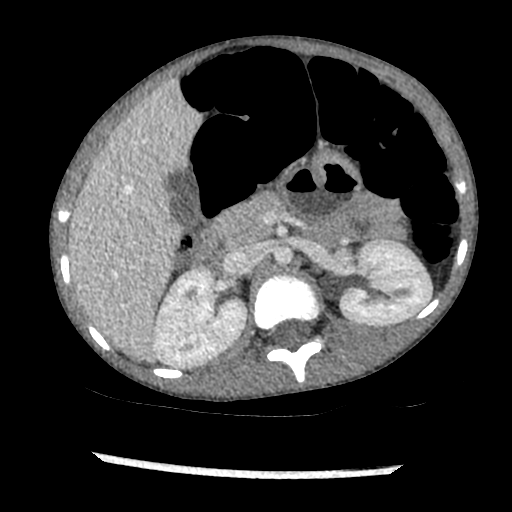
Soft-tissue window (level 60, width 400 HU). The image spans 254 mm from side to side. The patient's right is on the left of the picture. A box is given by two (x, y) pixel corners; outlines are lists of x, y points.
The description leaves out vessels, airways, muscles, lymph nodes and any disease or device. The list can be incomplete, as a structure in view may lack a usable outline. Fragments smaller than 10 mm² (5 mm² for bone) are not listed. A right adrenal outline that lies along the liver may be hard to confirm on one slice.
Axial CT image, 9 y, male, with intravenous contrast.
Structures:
[{"structure": "spinal canal", "location": ["outline (288, 319) (301, 320) (306, 324) (308, 329) (308, 335) (306, 340) (301, 345) (293, 349) (288, 349) (280, 346) (274, 340) (273, 337) (273, 330) (275, 326) (280, 322)"]},
{"structure": "liver", "location": ["outline (172, 78) (176, 79) (183, 101) (202, 119) (188, 145) (187, 165) (172, 171) (166, 179) (169, 212) (180, 230) (180, 237) (171, 272) (151, 324) (150, 349) (155, 363) (150, 365) (116, 348) (82, 309) (72, 282) (68, 228) (82, 183) (110, 133) (139, 99)"], "area": "54.8 cm²"},
{"structure": "gallbladder", "location": ["outline (182, 169) (189, 170) (193, 176) (195, 181) (198, 208) (197, 222) (193, 226) (186, 229) (182, 227) (172, 216) (171, 197) (168, 190) (169, 177) (174, 172)"], "area": "3.6 cm²"},
{"structure": "stomach", "location": ["outline (324, 147) (340, 152) (355, 166) (360, 180) (360, 190) (354, 200) (337, 213) (324, 218) (305, 217) (294, 212) (285, 203) (278, 190) (278, 182) (288, 170) (308, 164) (312, 152)"], "area": "10.3 cm²"},
{"structure": "pancreas", "location": ["outline (267, 190) (274, 191) (286, 208) (285, 211) (270, 210) (263, 216) (263, 223) (272, 227) (274, 232) (264, 238) (235, 247) (226, 247) (221, 244) (212, 228) (215, 220) (228, 210)"], "area": "6.0 cm²"},
{"structure": "duodenum", "location": ["outline (206, 230) (209, 230) (216, 240) (227, 250) (222, 262) (222, 274) (220, 276) (216, 276) (207, 266) (203, 264) (197, 264) (193, 266) (192, 265) (192, 262) (202, 239) (203, 233)"], "area": "2.3 cm²"},
{"structure": "small intestine", "location": ["outline (362, 190) (379, 198) (397, 202) (399, 212) (408, 225) (406, 242) (395, 238) (370, 238) (361, 242) (339, 245) (330, 253) (322, 244) (302, 235) (302, 231) (311, 219) (323, 220) (342, 212) (356, 200)"], "area": "8.9 cm²"},
{"structure": "large intestine", "location": ["outline (253, 44) (324, 54) (357, 64) (381, 77) (422, 111) (449, 157) (456, 180) (460, 223) (455, 249) (448, 261) (434, 266) (423, 259) (410, 244) (409, 224) (398, 200) (380, 197) (366, 189) (360, 169) (351, 157) (334, 146) (319, 143) (254, 194) (219, 213) (209, 227) (202, 230) (187, 266) (181, 270) (174, 268) (182, 232) (201, 221) (198, 183) (190, 164) (189, 151) (192, 139) (205, 118) (185, 100) (179, 77) (210, 56)"], "area": "84.5 cm²"},
{"structure": "right kidney", "location": ["outline (196, 266) (205, 267) (216, 279) (216, 314) (227, 299) (236, 296) (244, 302) (247, 316) (241, 335) (221, 354) (199, 367) (179, 369) (155, 357) (152, 333) (166, 292) (183, 272)"], "area": "16.6 cm²"},
{"structure": "left kidney", "location": ["outline (373, 239) (396, 240) (405, 244) (418, 257) (431, 278) (433, 292) (430, 300) (416, 315) (394, 325) (369, 326) (351, 321) (341, 314) (338, 306) (341, 292) (348, 287) (390, 298) (387, 293) (372, 288) (367, 279) (356, 272) (338, 275) (332, 268) (332, 255) (337, 248) (350, 246) (357, 257) (360, 247)"], "area": "15.9 cm²"},
{"structure": "bones", "location": ["(58, 210)-(69, 221)", "(60, 256)-(69, 283)", "(89, 326)-(109, 349)", "(154, 368)-(181, 378)", "outline (275, 276) (295, 278) (306, 284) (315, 300) (317, 307) (316, 315) (309, 319) (286, 318) (267, 328) (259, 326) (254, 316) (256, 296) (262, 285)", "outline (316, 340) (318, 340) (321, 344) (321, 348) (318, 352) (312, 354) (306, 360) (304, 366) (304, 379) (302, 381) (298, 381) (293, 370) (285, 362) (279, 360) (271, 361) (267, 358) (268, 353) (273, 349) (286, 349) (290, 352) (295, 352) (304, 344)", "(418, 300)-(438, 317)", "(457, 182)-(465, 192)", "(457, 240)-(467, 264)"]},
{"structure": "skin surface", "location": ["outline (286, 37) (320, 40) (390, 64) (422, 84) (443, 107) (464, 146) (476, 189) (477, 234) (467, 276) (450, 308) (419, 342) (388, 365) (359, 379) (309, 391) (231, 402) (195, 401) (154, 391) (128, 378) (102, 359) (74, 327) (60, 302) (49, 248) (50, 216) (58, 187) (93, 124) (126, 91) (158, 68) (186, 54) (228, 42)"]}]